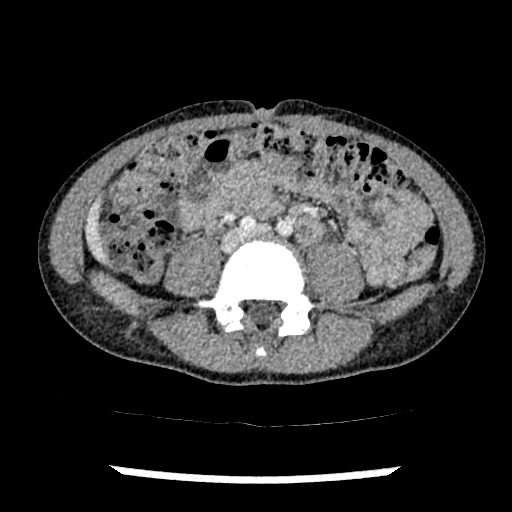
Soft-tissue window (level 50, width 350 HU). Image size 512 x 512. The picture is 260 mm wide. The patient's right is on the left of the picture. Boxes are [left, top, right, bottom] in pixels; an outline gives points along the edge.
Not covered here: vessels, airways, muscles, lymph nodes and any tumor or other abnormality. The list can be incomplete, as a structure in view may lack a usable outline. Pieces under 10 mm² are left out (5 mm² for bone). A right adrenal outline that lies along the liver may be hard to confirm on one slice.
Axial CT image, boy aged 9, IV contrast given.
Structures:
[{"structure": "liver", "location": ["outline 99,194 101,194 101,200 97,217 97,229 99,242 107,261 107,264 97,259 91,251 86,238 86,221 88,213 94,200"], "area": "1.9 cm²"},
{"structure": "small intestine", "location": ["outline 222,135 230,138 238,152 257,149 267,157 292,159 300,177 336,191 356,192 365,200 371,200 384,191 413,192 424,200 433,216 420,239 405,253 403,274 397,283 390,287 370,285 355,244 346,238 346,217 319,199 281,187 275,190 275,197 285,207 274,215 257,217 227,209 198,229 184,229 179,217 182,178 203,149", "[294, 216, 326, 243]"], "area": "38.1 cm²"},
{"structure": "large intestine", "location": ["outline 208,128 219,133 201,148 196,159 178,179 175,239 165,255 161,279 157,283 143,284 114,269 104,251 99,230 100,209 108,185 120,176 125,164 154,138", "outline 254,121 318,134 340,134 370,143 386,152 400,166 411,187 406,190 383,189 366,195 359,190 335,189 317,179 304,177 298,162 292,157 269,155 257,147 235,146 233,132", "outline 432,224 436,224 440,230 439,242 433,259 428,269 422,276 414,281 409,282 406,277 406,267 408,260 422,244 423,234 425,230"], "area": "45.8 cm²"},
{"structure": "bones", "location": ["outline 246,243 277,244 295,259 303,279 300,293 311,305 307,312 309,326 303,333 279,334 283,325 281,313 287,305 282,300 240,300 237,304 243,312 239,320 242,327 231,331 225,330 227,325 218,320 213,307 200,305 200,302 208,302 216,296 226,264", "[256, 348, 265, 355]"]},
{"structure": "skin surface", "location": ["outline 215,100 240,100 262,106 287,100 306,100 348,110 407,138 450,173 479,217 484,237 484,260 471,301 440,342 403,365 349,377 298,385 226,385 112,355 87,341 67,323 46,291 38,263 40,227 53,197 84,161 120,136 173,110"]}]